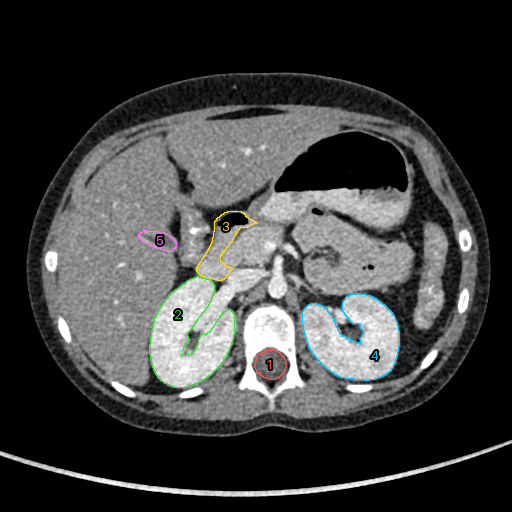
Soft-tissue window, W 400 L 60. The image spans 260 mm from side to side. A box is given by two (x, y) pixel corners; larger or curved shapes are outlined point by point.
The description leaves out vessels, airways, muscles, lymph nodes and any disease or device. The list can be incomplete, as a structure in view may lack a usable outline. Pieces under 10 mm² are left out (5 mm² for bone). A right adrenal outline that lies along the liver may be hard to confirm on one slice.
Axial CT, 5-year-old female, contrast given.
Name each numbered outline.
1: spinal canal
2: right kidney
3: duodenum
4: left kidney
5: gallbladder
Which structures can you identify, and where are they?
- Spinal canal: (254, 350)-(286, 379)
- Liver: outline (280, 114) (318, 118) (339, 127) (303, 145) (264, 185) (234, 203) (222, 206) (196, 203) (191, 197) (194, 185) (187, 178) (189, 172) (179, 167) (173, 157) (168, 158) (176, 169) (179, 188) (169, 232) (142, 229) (135, 235) (146, 246) (171, 253) (176, 260) (175, 274) (151, 321) (149, 379) (140, 386) (117, 381) (77, 339) (62, 295) (61, 264) (66, 231) (86, 186) (100, 168) (127, 149) (151, 136) (164, 137) (188, 122)
- Gallbladder: (138, 230)-(176, 251)
- Stomach: outline (346, 129) (370, 132) (402, 150) (411, 177) (411, 201) (407, 217) (399, 226) (378, 231) (318, 201) (312, 201) (297, 220) (287, 224) (261, 222) (246, 213) (248, 205) (268, 188) (273, 176) (299, 151) (324, 136)
- Pancreas: (222, 224)-(284, 265)
- Duodenum: outline (227, 211) (241, 211) (256, 223) (247, 227) (241, 227) (220, 256) (220, 260) (226, 266) (232, 268) (226, 277) (222, 280) (204, 277) (196, 271) (196, 267) (212, 241) (214, 221) (217, 217)
- Small intestine: outline (315, 202) (363, 232) (406, 242) (414, 252) (408, 279) (389, 287) (346, 294) (318, 293) (305, 276) (304, 253) (292, 236) (297, 222)
- Large intestine: (176, 192)-(209, 266); (413, 221)-(448, 329)
- Right kidney: outline (196, 276) (211, 280) (214, 292) (208, 306) (187, 333) (189, 340) (182, 353) (190, 354) (200, 335) (208, 332) (226, 309) (234, 314) (234, 334) (225, 358) (210, 375) (192, 385) (174, 387) (161, 381) (153, 370) (149, 353) (151, 330) (156, 313) (168, 295)
- Left kidney: outline (356, 293) (379, 300) (392, 312) (398, 326) (399, 345) (393, 367) (375, 379) (345, 378) (331, 372) (312, 353) (303, 330) (302, 311) (308, 304) (316, 303) (327, 309) (343, 336) (359, 342) (363, 333) (360, 325) (352, 323) (342, 311) (345, 297)
- Bones: (45, 251)-(57, 271); (58, 318)-(70, 341); (112, 382)-(134, 396); (180, 387)-(201, 397); outline (269, 306) (275, 306) (284, 311) (291, 319) (294, 331) (295, 363) (297, 373) (303, 383) (302, 386) (296, 385) (281, 390) (272, 398) (272, 401) (267, 395) (256, 389) (247, 387) (241, 389) (239, 387) (247, 365) (244, 340) (246, 320) (256, 309) with a hole (267, 347) (282, 352) (289, 362) (286, 380) (272, 393) (256, 379) (251, 366) (254, 356); (347, 385)-(371, 392); (421, 350)-(436, 368); (458, 289)-(468, 312); (459, 230)-(471, 250)
- Skin surface: outline (241, 72) (317, 74) (379, 90) (409, 107) (431, 127) (471, 186) (483, 215) (489, 244) (487, 305) (479, 331) (460, 366) (438, 392) (420, 405) (363, 427) (337, 433) (311, 434) (271, 427) (218, 439) (160, 435) (130, 427) (100, 409) (74, 386) (48, 351) (30, 304) (26, 258) (36, 211) (60, 165) (87, 130) (125, 100) (179, 80)